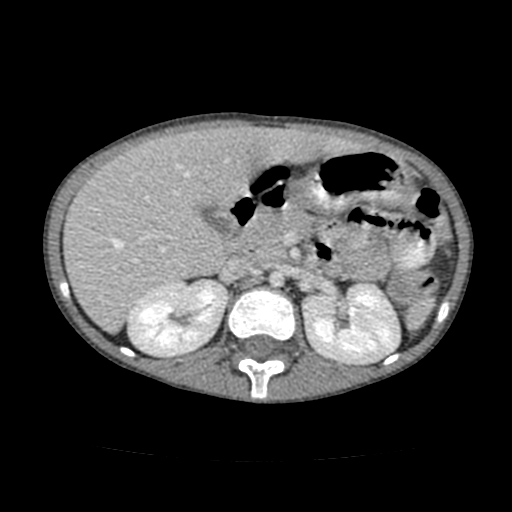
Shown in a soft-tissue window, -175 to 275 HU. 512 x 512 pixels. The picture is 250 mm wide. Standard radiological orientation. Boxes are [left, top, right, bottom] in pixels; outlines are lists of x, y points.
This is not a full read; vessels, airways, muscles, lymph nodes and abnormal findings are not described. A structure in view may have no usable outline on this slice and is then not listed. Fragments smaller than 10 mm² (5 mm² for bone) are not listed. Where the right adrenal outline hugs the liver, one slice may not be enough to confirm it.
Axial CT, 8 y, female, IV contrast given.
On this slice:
Spinal canal: [244, 334, 276, 357]
Liver: outline 226,126 313,132 363,145 330,155 270,161 247,175 246,192 230,205 197,204 195,213 213,233 224,253 223,266 215,272 174,277 153,286 134,303 116,333 107,331 81,305 66,265 64,223 74,197 100,167 134,146 182,132
Gallbladder: outline 198,207 214,208 212,214 215,217 221,215 226,216 230,223 230,232 228,236 224,239 220,239 199,214 196,209
Spleen: [407, 295, 436, 333]
Stomach: outline 361,149 384,152 404,167 410,185 398,208 383,210 358,203 339,215 326,216 302,210 269,214 259,207 257,196 273,185 300,178 325,158
Pancreas: outline 292,213 305,215 310,221 310,231 307,236 288,231 281,237 281,242 287,250 285,258 280,260 269,259 256,253 251,248 248,242 248,235 255,226 270,218 286,216
Duodenum: outline 246,195 253,197 261,213 261,217 247,230 244,242 238,245 234,245 232,244 232,237 235,232 235,225 226,213 225,209
Small intestine: outline 356,206 406,214 427,222 437,243 431,262 392,271 382,283 336,281 313,272 306,265 302,244 313,232 314,219 342,217
Large intestine: outline 286,162 294,162 296,164 295,171 290,177 276,181 257,193 252,192 250,190 250,182 253,176 260,169 270,164; [386, 267, 439, 305]; outline 423,181 430,183 441,193 449,214 452,238 444,245 439,242 431,222 412,212 408,205 415,184
Right kidney: outline 197,279 213,280 228,291 225,308 212,336 200,347 179,355 154,356 139,349 129,338 127,329 128,319 136,305 163,284 172,281 188,283
Left kidney: outline 359,283 378,286 392,305 399,320 399,345 383,358 367,364 329,359 318,353 308,340 302,302 313,294 331,294 336,299 336,310 344,318 347,316 347,290
Bones: [60, 282, 68, 296]; [122, 348, 131, 354]; outline 254,290 264,290 278,294 290,303 294,318 294,329 289,337 279,339 267,333 255,333 247,337 240,337 232,331 228,319 233,307 244,294; outline 248,358 254,360 257,363 264,363 269,360 279,360 283,363 283,369 280,372 273,373 268,377 266,384 266,394 264,397 252,396 252,380 249,375 246,372 242,371 238,366 241,360; [384, 354, 398, 364]; [438, 303, 448, 321]
Skin surface: outline 212,112 300,116 352,123 411,146 439,167 466,210 472,231 473,255 457,313 427,354 395,375 346,393 294,403 251,403 187,391 145,377 107,359 78,334 52,295 44,265 44,222 57,187 79,162 126,134 166,120